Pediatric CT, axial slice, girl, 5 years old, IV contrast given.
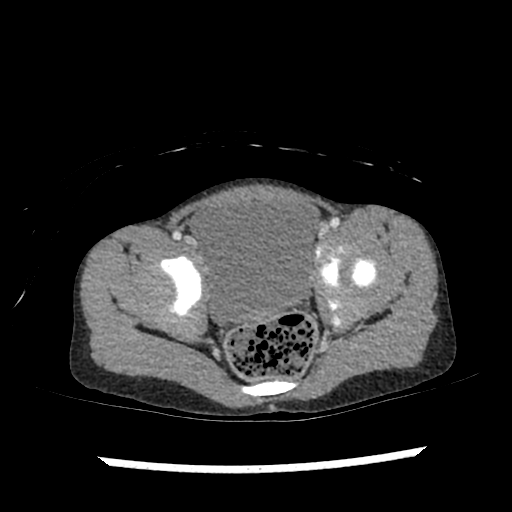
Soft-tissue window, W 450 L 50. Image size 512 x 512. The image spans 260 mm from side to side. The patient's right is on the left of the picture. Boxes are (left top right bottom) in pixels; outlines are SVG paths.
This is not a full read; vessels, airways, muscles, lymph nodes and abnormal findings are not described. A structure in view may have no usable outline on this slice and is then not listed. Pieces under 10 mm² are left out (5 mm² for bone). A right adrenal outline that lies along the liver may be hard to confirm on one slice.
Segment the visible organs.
Urinary bladder: outline M246 197L293 200L314 213L316 229L311 247L310 288L304 298L290 306L277 310H253L233 321L220 322L209 314L208 270L202 250L192 234L190 221L203 206Z
Rectum: outline M309 317L315 325L317 344L309 365L301 375L285 379L249 381L238 375L228 363L224 354V337L229 330L272 318L282 326L294 327Z
Uterus and cervix: (242 312 266 321)
Large intestine: (275 312 307 326)
Left femoral head: (352 260 375 285)
Other bones: outline M180 256H184L192 263L199 274L201 285V294L199 298L183 315H179L171 310L177 296L176 286L172 278L163 270L160 265L163 260L177 258Z; (242 381 294 395); (321 258 339 285)
Skin surface: outline M243 178L282 180L337 201L390 208L417 221L432 238L445 276L455 335V352L447 369L415 387L338 409L247 417L200 415L165 409L108 395L82 384L70 365V343L74 284L80 264L89 250L120 228L158 216L202 190Z